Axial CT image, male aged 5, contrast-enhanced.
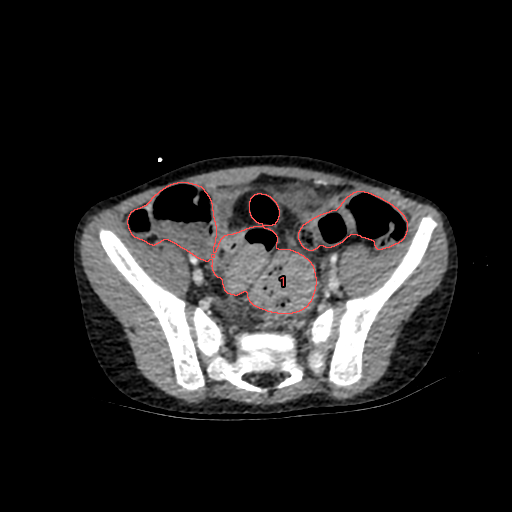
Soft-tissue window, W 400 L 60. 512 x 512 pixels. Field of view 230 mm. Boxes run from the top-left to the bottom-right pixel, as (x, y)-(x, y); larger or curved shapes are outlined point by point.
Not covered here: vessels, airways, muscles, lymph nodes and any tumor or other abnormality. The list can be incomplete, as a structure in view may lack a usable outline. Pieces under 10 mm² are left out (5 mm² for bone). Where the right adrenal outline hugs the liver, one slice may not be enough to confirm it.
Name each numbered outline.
1: large intestine
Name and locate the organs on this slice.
- Large intestine: outline (177, 182) (201, 186) (209, 196) (216, 225) (214, 252) (224, 235) (261, 226) (250, 215) (249, 201) (257, 193) (270, 196) (278, 206) (279, 216) (275, 224) (263, 226) (276, 234) (276, 247) (298, 252) (313, 265) (316, 285) (308, 305) (292, 313) (259, 308) (249, 301) (245, 291) (234, 295) (224, 290) (222, 280) (212, 270) (211, 259) (200, 259) (167, 239) (152, 245) (134, 237) (127, 224) (130, 212) (145, 205) (166, 186); outline (356, 191) (371, 193) (396, 207) (407, 221) (404, 238) (389, 247) (377, 249) (372, 240) (351, 234) (331, 247) (320, 245) (313, 250) (304, 248) (298, 239) (302, 225) (320, 214) (335, 210) (347, 196)
- Urinary bladder: (292, 190)-(307, 205)
- Bones: outline (102, 230) (112, 232) (156, 287) (183, 305) (183, 317) (190, 328) (189, 333) (203, 378) (202, 386) (187, 389) (178, 383) (172, 354) (159, 320) (141, 294) (111, 261) (101, 243); (194, 310)-(221, 355); outline (255, 334) (287, 335) (292, 339) (291, 357) (295, 366) (302, 373) (299, 381) (278, 387) (291, 376) (290, 372) (282, 369) (279, 363) (263, 369) (253, 369) (241, 375) (244, 382) (261, 390) (258, 392) (239, 388) (227, 379) (214, 379) (209, 375) (208, 366) (217, 357) (234, 365) (237, 362) (240, 339) (244, 335); (312, 309)-(333, 345); (312, 354)-(321, 368); outline (424, 217) (430, 217) (436, 225) (419, 263) (384, 302) (371, 323) (361, 353) (360, 377) (349, 385) (338, 385) (330, 379) (330, 369) (339, 337) (340, 320) (347, 309) (346, 303) (349, 300) (365, 298) (384, 285) (407, 253)
- Skin surface: outline (248, 155) (303, 156) (331, 162) (382, 184) (419, 195) (434, 204) (447, 219) (457, 253) (455, 288) (449, 312) (427, 363) (399, 391) (356, 405) (281, 413) (208, 415) (168, 411) (140, 403) (121, 392) (102, 369) (86, 331) (74, 269) (74, 240) (84, 215) (103, 200) (195, 162)